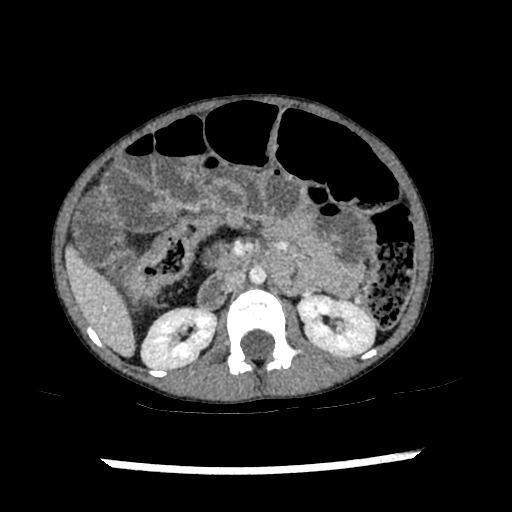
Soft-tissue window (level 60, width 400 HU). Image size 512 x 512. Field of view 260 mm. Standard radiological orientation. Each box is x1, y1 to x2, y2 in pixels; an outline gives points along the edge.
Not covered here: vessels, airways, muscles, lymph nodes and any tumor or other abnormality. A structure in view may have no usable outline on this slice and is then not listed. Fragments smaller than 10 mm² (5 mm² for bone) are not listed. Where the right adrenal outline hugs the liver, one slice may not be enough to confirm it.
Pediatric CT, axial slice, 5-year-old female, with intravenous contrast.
Outlined structures:
[{"structure": "vertebral canal", "location": ["outline [250, 331, 261, 331, 268, 335, 271, 346, 269, 352, 265, 356, 259, 358, 251, 357, 243, 351, 241, 347, 242, 338]"]},
{"structure": "liver", "location": ["outline [69, 245, 123, 299, 134, 338, 134, 352, 130, 357, 120, 354, 107, 345, 81, 311, 68, 277, 65, 250]"]},
{"structure": "pancreas", "location": ["x1=218 y1=255 x2=238 y2=267"]},
{"structure": "duodenum", "location": ["outline [223, 269, 228, 269, 229, 271, 225, 277, 227, 293, 222, 305, 216, 310, 207, 310, 202, 308, 197, 301, 197, 294, 199, 289, 211, 275]", "x1=237 y1=247 x2=267 y2=270"]},
{"structure": "small bowel", "location": ["outline [189, 113, 199, 114, 204, 141, 221, 161, 249, 169, 273, 166, 299, 180, 312, 203, 342, 206, 368, 221, 373, 232, 372, 262, 353, 297, 346, 298, 319, 289, 290, 296, 274, 291, 263, 265, 271, 248, 306, 261, 310, 261, 313, 255, 296, 240, 269, 241, 259, 234, 232, 228, 222, 213, 213, 211, 181, 214, 170, 225, 157, 231, 130, 231, 126, 242, 136, 255, 119, 287, 82, 255, 70, 234, 71, 217, 81, 196, 97, 182, 127, 144]", "outline [219, 240, 225, 241, 229, 245, 230, 250, 228, 253, 222, 255, 217, 259, 216, 265, 214, 267, 204, 267, 200, 262, 200, 254, 202, 248, 212, 242]"]},
{"structure": "large bowel", "location": ["outline [192, 214, 218, 214, 224, 223, 197, 246, 189, 271, 182, 278, 166, 286, 146, 306, 135, 307, 123, 289, 131, 266, 148, 252, 155, 240, 180, 217]", "outline [235, 100, 272, 102, 333, 119, 360, 135, 390, 169, 407, 200, 417, 241, 413, 291, 392, 327, 380, 328, 363, 300, 375, 258, 374, 228, 364, 213, 341, 203, 313, 201, 306, 183, 277, 165, 238, 165, 220, 158, 210, 148, 204, 134, 206, 116, 216, 106]"]},
{"structure": "right kidney", "location": ["outline [182, 307, 198, 308, 215, 315, 217, 323, 211, 341, 200, 350, 195, 360, 182, 367, 174, 369, 148, 367, 141, 358, 141, 347, 150, 327, 162, 315]"]},
{"structure": "left kidney", "location": ["outline [316, 294, 334, 296, 362, 309, 375, 326, 372, 345, 367, 350, 351, 357, 335, 356, 313, 345, 305, 333, 304, 323, 297, 312, 297, 305, 303, 298]"]},
{"structure": "bone", "location": ["x1=87 y1=328 x2=101 y2=346", "x1=150 y1=370 x2=166 y2=377", "outline [251, 289, 267, 292, 278, 300, 284, 314, 286, 343, 296, 352, 287, 368, 281, 366, 268, 369, 267, 365, 274, 360, 274, 337, 264, 329, 253, 328, 240, 339, 240, 347, 244, 355, 243, 361, 251, 369, 233, 374, 230, 372, 228, 364, 231, 352, 227, 314, 231, 304, 241, 294]"]},
{"structure": "body surface (skin)", "location": ["outline [242, 95, 272, 95, 320, 106, 386, 147, 415, 186, 427, 216, 433, 249, 431, 284, 421, 317, 404, 343, 379, 365, 341, 387, 295, 399, 237, 405, 191, 403, 166, 397, 126, 379, 86, 348, 70, 325, 55, 289, 51, 267, 52, 232, 67, 192, 87, 165, 106, 148, 150, 122, 194, 102]"]}]